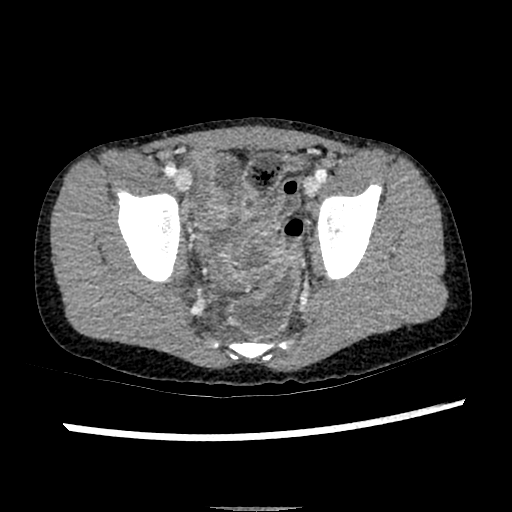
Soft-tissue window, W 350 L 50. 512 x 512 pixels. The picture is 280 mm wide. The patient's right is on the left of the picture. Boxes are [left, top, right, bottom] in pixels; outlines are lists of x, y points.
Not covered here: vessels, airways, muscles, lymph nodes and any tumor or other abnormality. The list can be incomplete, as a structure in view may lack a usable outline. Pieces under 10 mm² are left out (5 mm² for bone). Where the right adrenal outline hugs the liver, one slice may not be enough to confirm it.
Axial CT, 10-year-old boy, IV contrast given.
Outlined structures:
- Small bowel: outline 191,148 235,154 302,154 313,158 314,162 308,172 283,178 268,208 241,232 204,236 196,229 191,212 194,174 182,160
- Large bowel: outline 298,174 303,175 300,186 301,201 291,215 282,219 277,228 268,279 264,283 244,289 227,289 219,286 212,274 211,260 260,220 273,205 280,184
- Rectum: outline 294,216 303,221 305,232 301,243 300,286 291,307 288,329 282,335 272,338 244,339 228,307 270,279 280,226 285,218
- Bone: outline 120,192 127,192 137,197 167,194 175,200 180,226 179,240 172,271 166,279 155,281 145,276 131,257 118,223; [230, 343, 272, 357]; outline 371,185 378,185 381,190 367,247 350,273 342,278 332,278 327,273 320,249 318,236 320,208 327,198 356,196
- Body surface (skin): outline 248,117 294,120 378,140 403,150 428,171 449,204 467,263 471,308 459,335 440,347 368,373 317,383 253,387 141,379 74,355 53,339 42,321 36,300 34,248 44,198 60,171 82,153 101,144 191,124